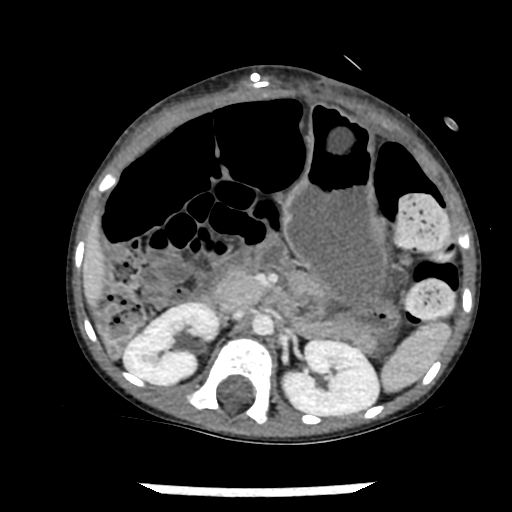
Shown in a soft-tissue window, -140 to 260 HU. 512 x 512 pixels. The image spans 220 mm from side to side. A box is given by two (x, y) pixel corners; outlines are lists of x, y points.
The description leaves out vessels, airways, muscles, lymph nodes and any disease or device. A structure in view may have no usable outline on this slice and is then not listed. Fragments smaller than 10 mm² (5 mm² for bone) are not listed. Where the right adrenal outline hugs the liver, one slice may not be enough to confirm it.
Transverse CT slice, 4-year-old female, with intravenous contrast.
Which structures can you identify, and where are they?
Liver at outline (94, 221) (98, 226) (99, 234) (103, 242) (105, 256) (103, 284) (99, 298) (94, 305) (86, 297) (83, 277) (83, 263) (88, 230). The large intestine is at outline (274, 95) (300, 96) (306, 103) (304, 133) (309, 144) (309, 156) (302, 176) (280, 196) (263, 194) (234, 179) (218, 179) (207, 191) (190, 199) (162, 226) (150, 231) (144, 243) (146, 263) (139, 277) (148, 319) (128, 340) (121, 357) (112, 361) (106, 354) (87, 305) (94, 307) (98, 304) (104, 287) (107, 258) (99, 210) (119, 172) (161, 134) (200, 112) (225, 102); outline (386, 138) (396, 139) (411, 148) (442, 191) (451, 210) (459, 254) (460, 288) (454, 314) (447, 321) (439, 319) (412, 327) (405, 322) (402, 298) (412, 255) (380, 239) (372, 196) (374, 155) (378, 144). The right kidney is at outline (187, 302) (201, 302) (209, 306) (215, 312) (219, 323) (219, 331) (210, 342) (198, 337) (192, 338) (185, 331) (174, 336) (173, 347) (176, 350) (186, 348) (196, 356) (196, 370) (188, 378) (166, 386) (150, 383) (129, 372) (122, 357) (130, 341) (165, 311). Small intestine: outline (223, 180) (243, 184) (259, 194) (278, 199) (282, 207) (283, 235) (290, 250) (332, 295) (348, 304) (372, 304) (386, 285) (388, 264) (404, 268) (406, 280) (399, 300) (403, 330) (381, 359) (372, 361) (355, 346) (336, 338) (301, 336) (279, 311) (278, 298) (283, 286) (279, 274) (270, 270) (233, 269) (196, 300) (183, 301) (161, 311) (147, 304) (142, 293) (141, 276) (148, 262) (148, 236) (181, 212) (193, 198) (208, 192). Duodenum: (200, 290)-(236, 321). Pancreas: outline (234, 270) (246, 272) (266, 289) (265, 294) (258, 302) (254, 304) (240, 304) (229, 308) (219, 302) (215, 295) (216, 287) (229, 273). Spinal canal at outline (230, 375) (244, 376) (252, 383) (255, 391) (255, 398) (252, 405) (233, 416) (225, 412) (217, 399) (218, 385) (224, 378). Left kidney at outline (316, 338) (345, 343) (366, 357) (373, 367) (379, 386) (377, 398) (372, 404) (353, 413) (322, 416) (301, 411) (290, 403) (280, 385) (280, 378) (287, 370) (308, 374) (321, 389) (328, 388) (324, 377) (311, 369) (305, 360) (305, 346). Stomach: outline (318, 101) (338, 107) (371, 131) (370, 198) (375, 232) (385, 255) (386, 275) (379, 295) (364, 305) (346, 301) (329, 290) (294, 251) (286, 237) (284, 205) (308, 168) (311, 149) (309, 113). Spleen at outline (435, 322) (443, 322) (451, 329) (450, 335) (437, 358) (413, 383) (397, 391) (386, 393) (381, 377) (385, 362) (395, 353) (398, 346) (418, 328). Skeleton at (75, 242)-(84, 266); (84, 320)-(95, 340); (99, 174)-(115, 190); (123, 372)-(143, 386); outline (239, 339) (257, 342) (267, 351) (271, 360) (266, 418) (261, 423) (247, 414) (255, 401) (256, 389) (250, 379) (240, 373) (229, 374) (218, 383) (215, 392) (217, 402) (215, 409) (198, 408) (190, 402) (189, 397) (204, 385) (223, 347) (229, 342); (302, 414)-(320, 424); (365, 406)-(382, 418); (423, 362)-(440, 384); (458, 234)-(469, 247); (463, 289)-(471, 311). Outer skin contour at outline (255, 65) (285, 65) (316, 72) (357, 87) (402, 112) (428, 137) (445, 160) (473, 220) (480, 252) (479, 296) (473, 327) (461, 355) (441, 385) (416, 410) (394, 423) (366, 433) (319, 443) (274, 445) (233, 441) (172, 425) (134, 406) (111, 388) (91, 366) (74, 334) (66, 295) (70, 233) (80, 202) (114, 144) (140, 115) (164, 98) (217, 74).